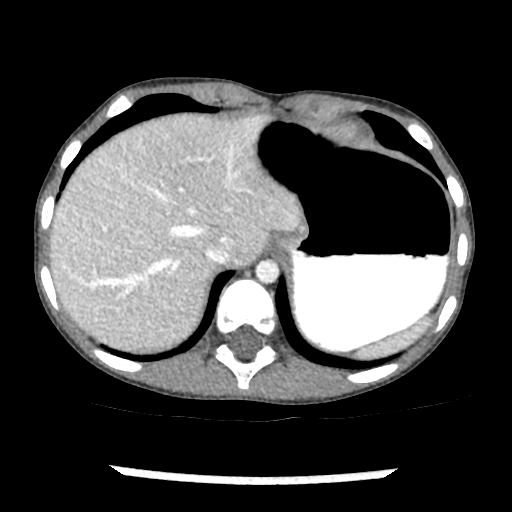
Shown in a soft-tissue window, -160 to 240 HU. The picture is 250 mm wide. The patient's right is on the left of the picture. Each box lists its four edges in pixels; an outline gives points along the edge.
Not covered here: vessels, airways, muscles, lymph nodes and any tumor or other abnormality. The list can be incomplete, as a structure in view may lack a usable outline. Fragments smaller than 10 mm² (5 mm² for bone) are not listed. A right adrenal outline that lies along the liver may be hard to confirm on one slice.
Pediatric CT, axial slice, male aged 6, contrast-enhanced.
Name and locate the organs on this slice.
[{"structure": "liver", "location": ["outline (253, 115) (271, 116) (255, 132) (253, 154) (261, 171) (295, 201) (299, 210) (297, 228) (271, 229) (261, 253) (249, 265) (218, 267) (210, 278) (198, 324) (185, 339) (172, 347) (152, 353) (132, 352) (108, 345) (84, 331) (58, 297) (50, 257) (54, 215) (81, 163) (114, 136) (157, 118) (197, 116) (231, 120)"]},
{"structure": "right lung", "location": ["outline (155, 94) (179, 94) (191, 99) (206, 109) (180, 109) (177, 111) (168, 111) (166, 113) (152, 115) (122, 129) (118, 129) (92, 147) (69, 172) (82, 147) (107, 122) (131, 108) (139, 100)", "outline (224, 273) (228, 273) (229, 275) (217, 294) (215, 306) (210, 321) (207, 324) (204, 331) (193, 344) (187, 348) (180, 349) (180, 347) (183, 344) (185, 344) (197, 332) (200, 327) (206, 315) (206, 311) (208, 309) (212, 287) (216, 279) (221, 274)"]},
{"structure": "vertebral canal", "location": ["left=230, top=327, right=260, bottom=358"]},
{"structure": "stomach", "location": ["outline (273, 119) (300, 122) (336, 140) (403, 158) (427, 171) (440, 183) (451, 209) (447, 274) (438, 300) (415, 323) (345, 352) (321, 349) (303, 334) (294, 316) (289, 259) (276, 244) (280, 238) (299, 236) (304, 232) (302, 212) (294, 197) (260, 167) (255, 154) (258, 130)"]},
{"structure": "heart", "location": ["left=321, top=116, right=373, bottom=143"]},
{"structure": "spleen", "location": ["outline (428, 315) (431, 317) (429, 325) (412, 343) (406, 347) (388, 355) (371, 359) (361, 359) (351, 355) (357, 350) (390, 338) (411, 328)"]},
{"structure": "bone", "location": ["left=41, top=197, right=53, bottom=228", "left=41, top=267, right=57, bottom=308", "left=61, top=141, right=80, bottom=167", "outline (96, 350) (129, 360) (139, 364) (140, 367) (135, 371) (125, 371) (116, 369) (102, 361) (96, 355)", "left=107, top=96, right=130, bottom=116", "outline (222, 345) (226, 346) (232, 353) (234, 359) (242, 364) (248, 364) (253, 362) (256, 358) (257, 353) (266, 346) (270, 347) (274, 352) (273, 359) (268, 364) (262, 366) (249, 379) (248, 386) (246, 388) (241, 388) (238, 386) (238, 379) (233, 371) (216, 357) (218, 353) (217, 349)", "left=218, top=280, right=273, bottom=333", "outline (390, 364) (395, 364) (397, 366) (392, 372) (370, 382) (354, 382) (348, 377) (353, 374)", "left=408, top=124, right=432, bottom=148", "left=437, top=296, right=456, bottom=330", "left=447, top=176, right=463, bottom=206", "left=457, top=234, right=467, bottom=264"]},
{"structure": "body surface (skin)", "location": ["outline (174, 78) (220, 78) (269, 92) (325, 90) (356, 94) (404, 109) (427, 125) (465, 186) (474, 241) (459, 312) (443, 339) (422, 361) (396, 379) (350, 397) (324, 403) (282, 405) (185, 399) (150, 391) (106, 373) (68, 343) (48, 316) (35, 280) (34, 217) (41, 188) (66, 142) (109, 98) (136, 84)"]}]